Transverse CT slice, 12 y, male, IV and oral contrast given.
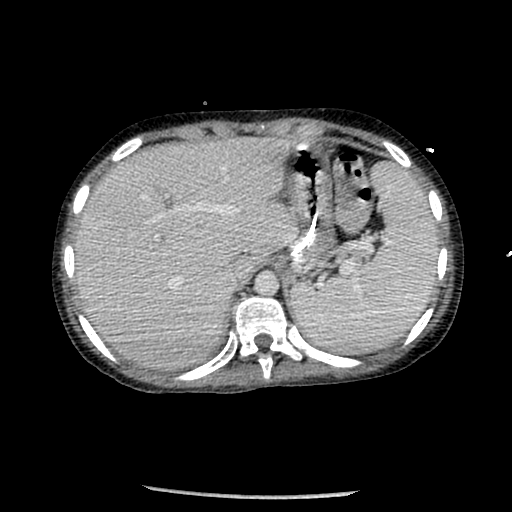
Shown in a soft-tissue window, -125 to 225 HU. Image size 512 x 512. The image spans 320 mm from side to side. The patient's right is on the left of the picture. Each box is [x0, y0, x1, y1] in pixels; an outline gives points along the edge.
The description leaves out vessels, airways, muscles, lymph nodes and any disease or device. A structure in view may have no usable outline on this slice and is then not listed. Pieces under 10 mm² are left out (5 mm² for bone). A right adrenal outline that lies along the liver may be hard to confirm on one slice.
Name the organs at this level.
Liver, spinal canal, stomach, spleen and large intestine.
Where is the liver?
Outline 229,137 263,137 291,143 276,200 297,218 299,233 291,242 264,257 235,287 221,336 206,358 177,370 155,370 135,365 119,355 99,335 80,301 74,246 86,203 104,174 136,152 161,145.
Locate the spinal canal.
At [253, 333, 273, 349].
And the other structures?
Stomach: outline 303,140 318,144 327,154 337,244 324,263 308,275 297,276 286,270 278,256 301,235 300,221 288,192 287,176 294,148
Spleen: outline 379,161 390,161 403,167 427,200 437,238 435,279 424,310 400,338 364,353 332,353 314,345 303,333 292,306 291,287 294,283 321,284 336,277 350,276 375,254 384,230 382,205 371,178 372,166
Large intestine: outline 344,149 354,150 363,156 373,193 373,203 367,218 362,228 354,235 343,233 334,219 336,188 332,163 336,155
Skeleton: [64, 246, 74, 277]; [73, 186, 88, 213]; outline 80,316 88,322 113,359 106,356 91,341 82,327 80,322; outline 136,138 138,138 141,142 134,150 118,160 113,159 114,154 119,148; outline 230,332 232,332 235,336 235,350 233,355 223,365 208,374 195,379 182,379 180,377 207,363 218,355 228,342; outline 253,297 272,299 279,304 286,322 285,340 300,354 300,358 295,359 280,350 272,350 270,346 273,338 269,333 264,331 257,333 253,337 253,342 257,350 247,355 242,355 240,352 242,343 237,330 236,312 242,302; [259, 357, 272, 377]; outline 293,326 296,328 302,339 313,348 332,355 355,360 358,363 348,367 338,367 311,357 306,352 305,349 296,346 288,337 288,334; outline 385,142 400,149 406,155 410,164 408,166 404,166 397,161 385,146; outline 429,309 431,309 432,311 425,326 411,341 406,343 406,340 411,329; [429, 191, 441, 219]; [437, 249, 447, 278]
Outer skin contour: outline 284,108 343,108 362,112 396,130 429,159 453,200 463,240 461,294 457,311 444,337 429,352 399,371 370,379 324,385 264,387 237,393 148,393 128,387 97,369 82,356 66,332 52,287 52,252 58,215 79,172 113,136 146,118 201,109